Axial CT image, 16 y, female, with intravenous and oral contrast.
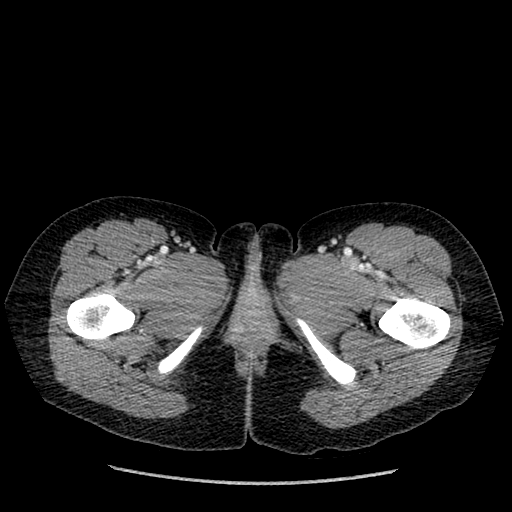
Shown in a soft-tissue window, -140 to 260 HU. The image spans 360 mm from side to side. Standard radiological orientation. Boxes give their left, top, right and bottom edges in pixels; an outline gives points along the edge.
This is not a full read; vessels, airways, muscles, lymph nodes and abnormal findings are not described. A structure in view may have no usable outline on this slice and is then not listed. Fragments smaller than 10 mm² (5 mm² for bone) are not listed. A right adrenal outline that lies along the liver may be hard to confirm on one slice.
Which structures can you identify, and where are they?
| Label | Position |
|---|---|
| Rectum | outline (248, 334) (253, 334) (257, 338) (257, 345) (252, 353) (247, 349) (244, 343) (244, 337) |
| Right proximal femur | outline (103, 295) (113, 297) (124, 308) (130, 311) (134, 315) (132, 324) (125, 329) (103, 337) (87, 338) (79, 335) (72, 329) (68, 321) (68, 310) (70, 306) (77, 300) |
| Left proximal femur | outline (400, 300) (412, 300) (429, 304) (446, 313) (449, 323) (445, 335) (431, 345) (417, 347) (386, 333) (380, 327) (379, 320) |
| Other bones | left=108, top=291, right=113, bottom=295; outline (196, 328) (200, 329) (199, 335) (187, 353) (172, 369) (164, 373) (161, 372) (159, 368) (160, 363) (176, 349); outline (299, 320) (302, 320) (319, 341) (338, 359) (350, 365) (353, 368) (355, 372) (353, 383) (350, 385) (341, 383) (328, 372) (300, 327) (298, 323) |
| Skin surface | outline (111, 196) (136, 196) (177, 204) (200, 214) (221, 230) (240, 223) (277, 224) (295, 230) (328, 210) (370, 202) (400, 202) (427, 208) (448, 220) (467, 239) (487, 272) (501, 311) (501, 324) (491, 354) (472, 391) (459, 405) (410, 431) (352, 451) (328, 450) (296, 455) (254, 443) (222, 451) (184, 451) (132, 441) (104, 431) (58, 409) (44, 398) (16, 344) (6, 310) (6, 296) (26, 252) (48, 225) (78, 206) |